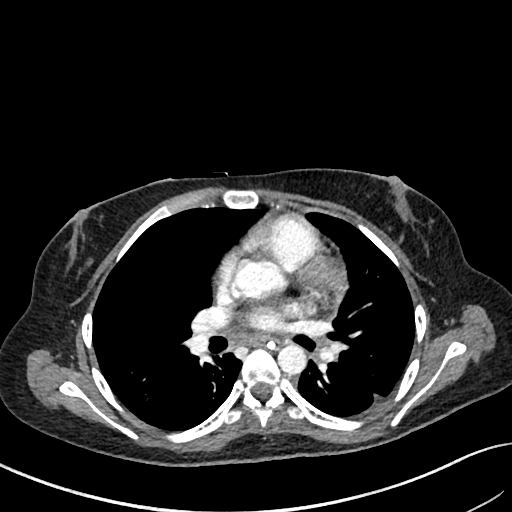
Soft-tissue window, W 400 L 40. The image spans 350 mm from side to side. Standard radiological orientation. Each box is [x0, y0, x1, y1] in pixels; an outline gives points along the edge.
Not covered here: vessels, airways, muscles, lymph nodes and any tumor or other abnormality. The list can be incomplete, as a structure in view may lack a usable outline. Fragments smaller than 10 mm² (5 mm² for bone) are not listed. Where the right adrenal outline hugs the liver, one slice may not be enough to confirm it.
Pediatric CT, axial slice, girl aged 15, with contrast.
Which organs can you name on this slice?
Spinal canal, right lung, left lung, heart, esophagus, right breast and left breast.
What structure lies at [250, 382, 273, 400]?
Spinal canal.
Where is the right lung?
Outline 217,206 238,210 260,209 263,214 222,257 213,276 212,302 191,320 191,334 185,344 203,361 209,356 210,338 221,336 227,342 227,350 241,362 241,368 227,397 207,418 188,429 163,430 134,415 112,391 94,352 92,313 106,277 150,226 187,209; 110.3 cm².
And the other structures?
Left lung: [294, 334, 315, 351]; outline 311,212 345,220 367,237 400,271 414,308 414,343 400,379 387,395 376,399 362,412 347,417 317,408 300,394 297,387 300,374 311,360 323,371 342,350 343,345 330,339 328,333 334,328 333,320 348,288 342,258 337,248 307,219; 64.2 cm²
Heart: outline 274,208 300,214 338,249 345,264 347,285 333,317 296,321 280,333 269,335 248,327 231,315 217,300 213,281 223,257; 55.9 cm²
Esophagus: [261, 337, 281, 351]; 1.2 cm²
Right breast: [61, 207, 106, 280]; 11.5 cm²
Left breast: outline 389,175 395,176 407,186 411,205 422,219 425,220 430,216 433,218 433,238 429,255 423,253 401,227 387,190 379,180 380,177; 8.5 cm²
Bones: outline 67,381 70,381 75,384 92,404 106,417 122,427 127,428 133,432 137,437 133,438 112,425 97,413 84,399 77,396 70,396 61,392 59,389 60,386; [81, 314, 91, 347]; outline 93,368 96,369 105,380 113,396 113,399 121,408 120,410 113,406 99,390 92,375; outline 164,206 170,214 156,220 149,225 118,258 120,251 136,230 151,215; outline 256,350 263,350 268,353 279,370 279,377 275,383 257,380 255,378 255,382 248,389 260,405 253,408 246,405 243,402 244,392 242,390 228,410 229,413 240,413 236,420 231,422 223,421 210,432 187,441 176,442 172,440 169,436 194,428 211,416 228,398 237,381 245,389 248,386 248,383 243,379 242,368 244,359; [224, 191, 257, 208]; [255, 409, 271, 426]; outline 283,379 287,380 302,398 321,412 343,420 357,422 359,423 359,425 351,430 341,430 328,428 313,423 305,416 292,417 289,411 295,409 295,414 298,415 301,410 281,388 279,389 279,391 283,398 283,401 275,407 267,406 266,403 271,398 275,387 279,387; outline 361,225 374,234 392,252 395,256 397,264 360,229 359,226; outline 455,341 463,344 466,347 465,350 462,353 451,357 446,361 432,384 407,408 399,421 395,425 392,425 391,423 393,419 402,408 420,390 425,387 438,372 442,366 447,349; outline 414,360 418,361 417,373 408,390 402,397 397,400 396,396 400,389 404,375 408,367; [415, 306, 426, 341]
Skin surface: outline 302,168 335,168 382,176 396,174 398,179 444,212 468,262 511,292 510,387 399,439 361,451 198,467 150,465 83,449 29,426 1,403 1,341 30,301 34,272 42,252 76,213 118,194 168,178 266,174